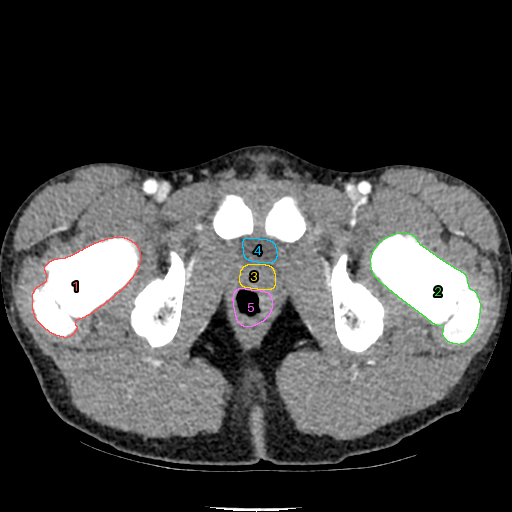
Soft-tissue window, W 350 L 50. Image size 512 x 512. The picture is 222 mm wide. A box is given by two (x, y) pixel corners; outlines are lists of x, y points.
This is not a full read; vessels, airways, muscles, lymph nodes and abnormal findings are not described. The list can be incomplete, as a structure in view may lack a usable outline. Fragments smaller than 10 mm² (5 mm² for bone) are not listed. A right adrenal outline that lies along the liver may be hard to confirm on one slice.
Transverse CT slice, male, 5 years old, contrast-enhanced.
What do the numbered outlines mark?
1: right proximal femur
2: left proximal femur
3: prostate
4: urinary bladder
5: rectum
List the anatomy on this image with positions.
- Urinary bladder: (242, 238)-(277, 262)
- Rectum: (232, 288)-(272, 326)
- Prostate: (239, 264)-(275, 289)
- Right proximal femur: outline (112, 237) (127, 238) (139, 248) (140, 262) (135, 274) (103, 305) (77, 319) (77, 328) (72, 335) (63, 337) (49, 332) (36, 320) (32, 310) (32, 293) (46, 280) (44, 266) (53, 259) (64, 258)
- Left proximal femur: outline (400, 232) (412, 234) (421, 245) (463, 272) (469, 287) (477, 293) (480, 302) (478, 324) (465, 343) (447, 341) (442, 335) (442, 325) (432, 323) (372, 273) (370, 257) (375, 246) (385, 237)
- Other bones: outline (172, 252) (181, 260) (186, 274) (180, 319) (174, 336) (167, 343) (153, 347) (144, 336) (139, 335) (133, 328) (131, 313) (135, 307) (135, 299) (144, 288) (152, 281) (162, 280) (165, 277) (172, 264); (213, 195)-(253, 239); (265, 197)-(305, 242); outline (344, 254) (346, 256) (345, 270) (350, 280) (353, 283) (361, 284) (368, 290) (384, 310) (381, 334) (360, 352) (345, 347) (339, 340) (335, 329) (331, 286) (328, 284) (334, 267)
- Outer skin contour: outline (249, 146) (279, 148) (339, 170) (393, 165) (430, 168) (467, 183) (492, 206) (510, 232) (511, 272) (507, 299) (510, 303) (481, 375) (454, 411) (391, 447) (338, 463) (200, 466) (167, 463) (119, 451) (79, 431) (52, 408) (1, 304) (4, 300) (0, 272) (1, 232) (21, 204) (47, 180) (79, 166) (117, 163) (148, 169) (176, 169)